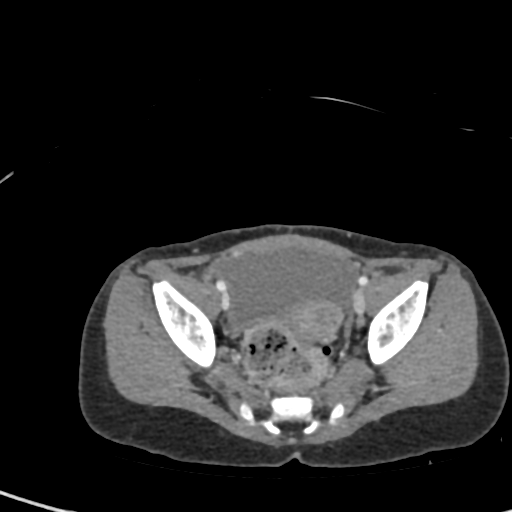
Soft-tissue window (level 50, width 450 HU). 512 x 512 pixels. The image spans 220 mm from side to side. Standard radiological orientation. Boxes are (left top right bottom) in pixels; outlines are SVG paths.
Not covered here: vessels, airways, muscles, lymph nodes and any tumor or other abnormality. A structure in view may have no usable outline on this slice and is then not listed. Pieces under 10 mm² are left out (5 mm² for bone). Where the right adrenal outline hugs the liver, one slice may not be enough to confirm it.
Pediatric CT, axial slice, 3-year-old boy, with contrast.
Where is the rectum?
Outline M267 323H275L287 329L302 349L331 346L332 352L327 361L325 376L318 385L298 393H283L259 385L248 376L242 357L244 336L251 328Z; area 8.4 cm².
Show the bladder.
Outline M289 244L346 258L354 263L358 278L351 311L346 314L334 300L318 298L277 317L231 330L228 326L230 292L226 282L209 271L211 265L221 255L233 250L246 247L271 249Z; area 15.7 cm².
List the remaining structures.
- Large bowel: outline M318 300L334 302L339 307L343 318L333 333L308 347H303L294 332L277 320L310 302Z; area 3.5 cm²
- Bone: outline M162 281H166L192 303L209 321L214 336L215 353L208 366H202L188 357L176 345L164 327L153 292V285Z; (241 405 252 420); (264 421 279 434); (272 397 311 416); (306 422 316 432); (330 404 343 422); outline M416 281L427 284L425 306L417 329L403 347L391 357L381 363H374L368 350V335L373 319L387 304Z
- Body surface (skin): outline M268 224L328 226L417 243L445 251L463 263L485 294L511 350L510 400L492 427L476 441L456 449L392 463L337 469L296 464L270 468L191 464L116 443L94 430L86 420L79 401L80 346L90 307L112 271L132 255L148 248L215 232Z